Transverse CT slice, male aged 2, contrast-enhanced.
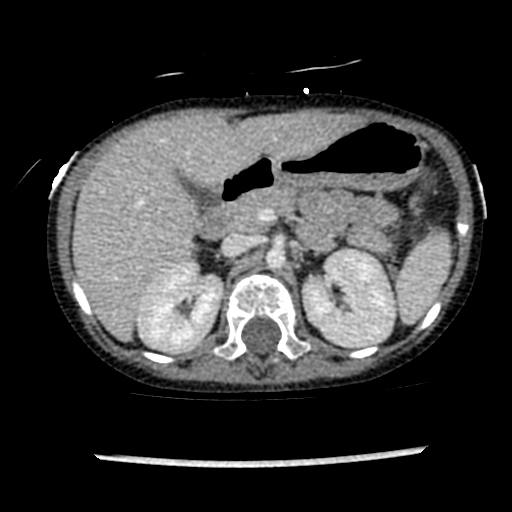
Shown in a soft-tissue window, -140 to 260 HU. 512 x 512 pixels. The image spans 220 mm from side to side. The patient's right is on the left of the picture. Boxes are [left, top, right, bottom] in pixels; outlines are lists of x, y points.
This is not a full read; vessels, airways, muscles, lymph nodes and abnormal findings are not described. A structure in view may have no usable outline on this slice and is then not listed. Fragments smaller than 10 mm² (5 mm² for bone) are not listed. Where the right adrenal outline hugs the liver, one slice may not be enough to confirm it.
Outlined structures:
- Liver: outline 196,113 215,114 232,123 279,113 348,114 367,120 299,157 277,157 259,152 225,175 219,192 196,181 177,166 175,178 198,211 191,236 190,256 155,271 147,278 135,297 132,337 127,342 121,341 94,313 74,267 73,230 80,192 94,166 120,138 165,118
- Right kidney: outline 183,260 199,263 199,274 217,274 221,278 223,291 217,315 202,340 193,349 172,355 149,349 140,339 135,326 136,299 154,273 171,268
- Gallbladder: outline 177,169 182,171 190,179 200,186 218,194 220,202 214,206 209,207 203,207 196,204 179,181 176,171
- Duodenum: outline 259,154 265,154 274,159 277,172 281,178 280,185 272,191 256,192 243,196 237,205 234,224 222,239 210,241 200,238 197,234 200,216 203,212 220,205 223,179
- Pancreas: outline 287,185 294,187 298,191 296,208 294,210 279,216 269,205 267,205 262,207 255,214 255,218 257,220 266,222 269,225 269,229 266,232 245,233 236,228 235,225 238,209 243,198 254,194 271,193; [387, 263, 398, 280]
- Spinal canal: [241, 319, 281, 350]
- Stomach: outline 373,120 401,124 422,139 423,162 412,184 402,189 352,189 283,183 277,159 303,158
- Small intestine: outline 304,187 324,192 344,190 355,198 361,195 374,198 381,192 382,198 397,206 401,213 396,225 384,229 395,245 392,251 382,257 367,248 349,243 342,236 335,238 337,245 325,255 314,249 308,250 293,233 299,217 300,189
- Left kidney: outline 343,246 365,250 377,258 394,291 395,325 391,335 380,344 362,348 340,347 328,341 306,317 301,299 303,278 312,273 321,274 325,257
- Spleen: outline 436,226 445,227 450,235 452,253 449,274 426,311 415,322 407,324 402,321 399,312 396,279 410,250 424,240
- Large intestine: [406, 190, 425, 215]
- Skeleton: [74, 283, 90, 313]; [144, 353, 171, 363]; outline 250,276 264,276 285,288 295,314 293,333 309,344 306,353 290,358 280,351 277,348 282,335 280,327 264,312 255,313 243,325 240,334 245,345 243,353 230,359 223,359 211,352 214,345 223,344 228,340 230,330 227,311 230,296 236,285; [351, 347, 376, 357]; [421, 303, 439, 327]; [459, 225, 466, 231]
- Outer skin contour: outline 305,91 360,96 417,114 447,130 467,153 481,181 485,221 476,276 460,311 443,333 414,359 381,377 356,385 284,393 187,393 150,387 113,369 72,328 50,280 46,226 50,191 59,170 75,152 107,128 163,102 187,97